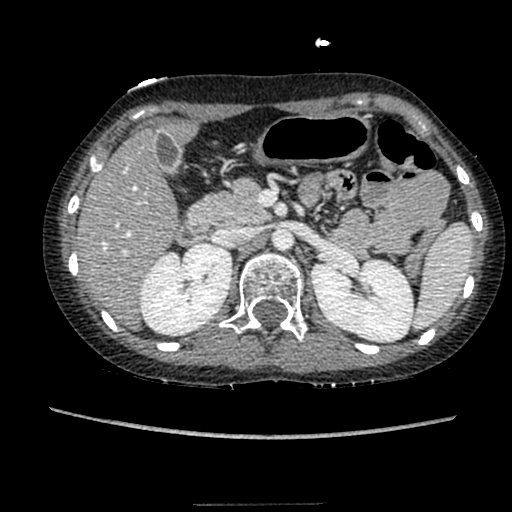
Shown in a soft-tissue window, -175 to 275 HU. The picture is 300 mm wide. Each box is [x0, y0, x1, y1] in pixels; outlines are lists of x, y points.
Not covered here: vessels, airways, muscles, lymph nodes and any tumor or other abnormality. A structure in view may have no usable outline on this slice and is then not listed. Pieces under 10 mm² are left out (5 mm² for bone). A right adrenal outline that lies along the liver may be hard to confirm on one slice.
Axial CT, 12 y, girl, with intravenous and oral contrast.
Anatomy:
[{"structure": "spinal canal", "location": ["[254, 300, 286, 325]"]},
{"structure": "liver", "location": ["outline 146,128 152,130 151,156 171,191 178,220 171,243 151,262 141,279 138,289 141,326 133,333 104,309 85,284 77,261 77,228 84,198 97,174 126,139", "[161, 122, 199, 144]"]},
{"structure": "gallbladder", "location": ["[152, 128, 181, 173]"]},
{"structure": "spleen", "location": ["outline 460,221 469,227 472,235 472,253 464,281 453,303 443,315 428,326 414,330 412,325 428,252 448,226"]},
{"structure": "stomach", "location": ["outline 336,113 355,114 368,122 370,141 359,155 331,162 265,164 256,159 256,142 273,121 290,116"]},
{"structure": "pancreas", "location": ["outline 238,178 249,178 258,184 260,191 256,195 256,200 269,213 270,220 235,227 211,227 196,223 188,217 186,212 193,203 209,194 231,191 232,183"]},
{"structure": "duodenum", "location": ["[177, 222, 207, 245]"]},
{"structure": "small intestine", "location": ["[297, 168, 357, 209]", "outline 374,169 389,175 399,170 417,173 435,170 448,181 450,190 440,215 411,235 407,253 373,253 374,247 370,246 367,249 369,257 360,259 329,239 328,233 338,227 342,215 352,208 365,210 369,222 374,221 375,209 364,205 360,198 362,177"]},
{"structure": "large intestine", "location": ["outline 386,116 400,121 427,142 439,158 438,165 426,171 410,169 386,171 380,165 374,145 376,124 381,118", "outline 439,220 445,220 445,223 427,248 423,256 417,276 415,280 412,281 408,278 406,274 404,268 404,260 415,247 426,229"]},
{"structure": "right kidney", "location": ["outline 200,243 214,244 229,252 231,273 227,295 214,315 197,329 178,336 159,333 144,321 140,307 142,282 156,259 169,252 181,258 190,247"]},
{"structure": "left kidney", "location": ["outline 371,259 395,267 405,277 411,290 409,328 401,338 388,343 367,339 327,320 318,304 311,278 311,269 321,262 356,271"]},
{"structure": "bones", "location": ["[68, 197, 79, 212]", "[68, 255, 77, 273]", "[90, 158, 100, 171]", "[102, 312, 116, 329]", "[158, 342, 178, 351]", "outline 264,254 286,259 297,268 301,275 299,308 306,329 300,339 291,330 281,326 288,311 279,301 264,299 253,306 252,313 259,323 257,327 247,327 237,331 232,327 220,325 238,311 240,280 247,263", "[357, 344, 377, 353]", "[419, 330, 433, 343]", "[457, 168, 468, 183]", "[464, 277, 473, 296]", "[472, 213, 481, 229]"]},
{"structure": "skin surface", "location": ["outline 300,72 360,72 392,80 419,98 479,161 495,189 505,228 501,280 481,324 442,363 412,377 368,385 327,387 271,380 226,387 189,387 142,379 109,363 68,322 54,298 44,269 44,214 62,167 104,113 126,93 188,74 265,77"]}]